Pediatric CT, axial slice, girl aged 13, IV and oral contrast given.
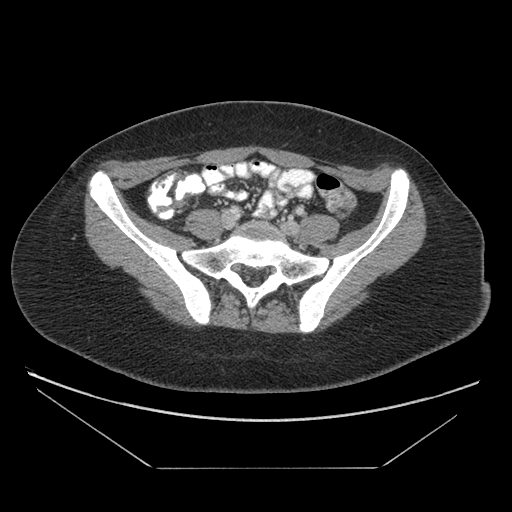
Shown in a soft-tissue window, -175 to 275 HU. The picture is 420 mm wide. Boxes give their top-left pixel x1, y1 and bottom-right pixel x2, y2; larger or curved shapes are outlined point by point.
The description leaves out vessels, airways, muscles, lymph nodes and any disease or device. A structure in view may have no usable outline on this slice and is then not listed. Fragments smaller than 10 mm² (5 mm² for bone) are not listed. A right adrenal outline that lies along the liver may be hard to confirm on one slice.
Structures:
Small intestine: outline [248, 159, 262, 160, 280, 168, 302, 168, 312, 171, 314, 178, 311, 197, 309, 199, 292, 197, 274, 217, 257, 218, 252, 214, 267, 187, 266, 179, 258, 175, 250, 179, 237, 176, 227, 178, 224, 183, 229, 189, 246, 190, 249, 193, 248, 197, 242, 201, 207, 193, 208, 188, 201, 173, 205, 164, 221, 165]
Large intestine: x1=146 y1=167 x2=205 y2=219; x1=315 y1=172 x2=357 y2=220
Bones: outline [97, 172, 108, 177, 131, 222, 152, 241, 174, 249, 184, 268, 201, 282, 210, 301, 208, 320, 205, 323, 194, 319, 186, 307, 183, 294, 177, 284, 152, 257, 119, 228, 90, 195, 90, 182]; outline [397, 170, 402, 170, 409, 182, 402, 216, 336, 286, 318, 324, 310, 331, 300, 329, 300, 301, 314, 284, 323, 279, 326, 269, 290, 284, 282, 282, 250, 307, 244, 294, 225, 278, 205, 273, 182, 256, 184, 251, 210, 248, 235, 235, 255, 241, 281, 241, 305, 256, 326, 258, 329, 269, 335, 257, 358, 248, 375, 231, 384, 214, 392, 174] with a hole [236, 262, 252, 266, 271, 265, 273, 273, 259, 287, 249, 288, 230, 270]
Skin surface: outline [229, 100, 292, 102, 328, 110, 382, 130, 423, 155, 469, 209, 483, 235, 490, 303, 477, 328, 446, 347, 382, 375, 341, 387, 291, 393, 216, 393, 157, 387, 95, 365, 42, 336, 22, 313, 10, 274, 16, 240, 35, 207, 83, 152, 105, 138, 169, 112]